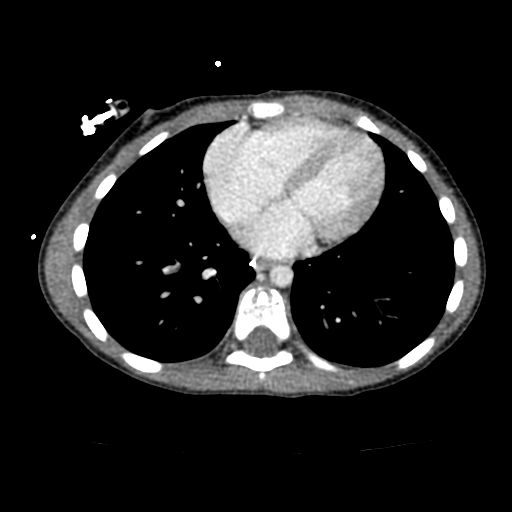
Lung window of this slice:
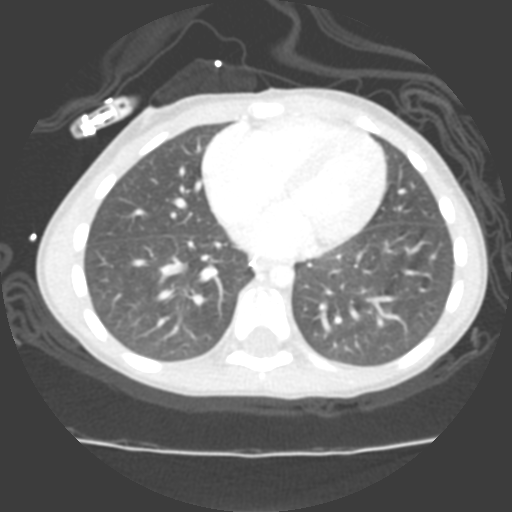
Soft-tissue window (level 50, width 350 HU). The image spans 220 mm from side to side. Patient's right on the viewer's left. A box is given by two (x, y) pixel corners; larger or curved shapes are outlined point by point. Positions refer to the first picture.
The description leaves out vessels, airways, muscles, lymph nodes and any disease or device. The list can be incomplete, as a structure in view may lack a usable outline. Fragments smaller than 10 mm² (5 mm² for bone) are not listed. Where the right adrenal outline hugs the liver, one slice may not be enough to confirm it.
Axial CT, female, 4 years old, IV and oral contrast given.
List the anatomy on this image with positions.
| Structure | Location |
|---|---|
| Spinal canal | (245, 327)-(278, 356) |
| Right lung | outline (206, 124) (224, 126) (205, 146) (201, 157) (201, 176) (195, 183) (195, 190) (203, 188) (211, 213) (233, 246) (247, 255) (247, 265) (253, 276) (237, 293) (231, 320) (211, 348) (193, 357) (163, 361) (133, 351) (106, 328) (94, 309) (88, 290) (84, 254) (92, 221) (114, 185) (140, 159) (167, 140) with a hole (174, 256) (186, 265) (185, 269) (162, 280) (159, 268) (172, 263) with a hole (209, 264) (218, 270) (221, 296) (213, 279) (206, 282) (199, 279) (199, 273) with a hole (163, 289) (174, 291) (170, 298) (159, 300) (157, 295) with a hole (193, 292) (204, 298) (199, 306) (190, 297) |
| Left lung | outline (372, 135) (386, 138) (399, 147) (433, 189) (451, 231) (455, 276) (443, 316) (424, 340) (384, 366) (355, 368) (329, 361) (307, 346) (292, 321) (288, 290) (294, 262) (318, 254) (353, 233) (375, 207) (384, 183) (384, 163) |
| Heart | outline (276, 117) (341, 122) (368, 135) (382, 150) (383, 189) (369, 217) (335, 245) (298, 258) (267, 257) (245, 249) (214, 213) (203, 178) (204, 156) (218, 134) (239, 122) |
| Esophagus | (248, 258)-(279, 272) |
| Bones | (71, 265)-(86, 295); (73, 224)-(88, 250); (84, 310)-(106, 340); (95, 175)-(115, 198); (123, 353)-(160, 372); (140, 132)-(167, 153); outline (235, 351) (241, 351) (250, 356) (258, 358) (273, 357) (283, 351) (289, 353) (292, 358) (288, 363) (276, 366) (269, 370) (268, 376) (264, 380) (260, 381) (255, 379) (252, 370) (249, 367) (231, 363) (227, 360) (228, 356); (235, 288)-(288, 339); (253, 103)-(282, 117); (310, 356)-(332, 369); (357, 116)-(379, 132); (399, 339)-(433, 367); (408, 151)-(426, 171); (440, 197)-(454, 222); (447, 281)-(463, 311); (454, 237)-(467, 265) |
| Skin surface | outline (274, 90) (326, 90) (360, 98) (391, 114) (433, 150) (468, 203) (483, 243) (484, 287) (472, 319) (451, 345) (418, 371) (389, 385) (345, 396) (189, 394) (147, 383) (113, 367) (89, 350) (61, 323) (43, 295) (38, 257) (42, 239) (54, 215) (120, 130) (134, 117) (198, 96) |